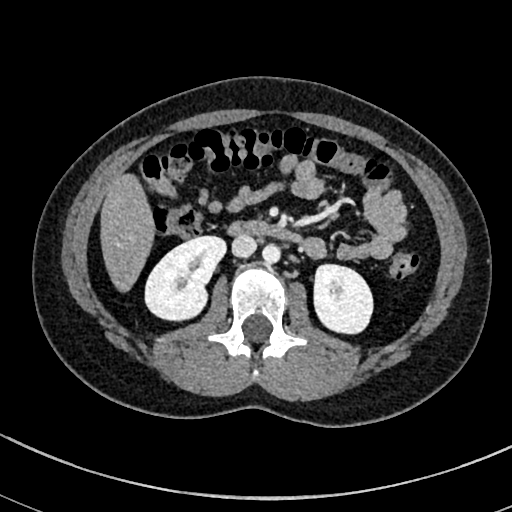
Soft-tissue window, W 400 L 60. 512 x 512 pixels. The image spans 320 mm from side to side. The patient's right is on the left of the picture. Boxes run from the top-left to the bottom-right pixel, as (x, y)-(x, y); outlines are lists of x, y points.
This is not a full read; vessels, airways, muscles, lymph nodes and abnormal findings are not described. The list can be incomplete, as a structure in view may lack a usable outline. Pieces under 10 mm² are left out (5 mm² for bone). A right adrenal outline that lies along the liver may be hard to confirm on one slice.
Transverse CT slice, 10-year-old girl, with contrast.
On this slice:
Liver: outline (127, 172) (135, 175) (145, 196) (152, 215) (154, 233) (139, 275) (129, 290) (121, 292) (113, 285) (104, 263) (100, 244) (100, 216) (111, 185) (120, 175). The small intestine is at (139, 141)-(193, 199); outline (271, 180) (282, 182) (286, 189) (273, 193) (266, 200) (260, 203) (246, 206) (236, 214) (228, 214) (223, 209) (221, 209) (216, 214) (211, 214) (207, 211) (206, 206) (200, 205) (196, 201) (200, 187) (208, 190) (209, 202) (218, 200) (226, 203) (238, 193) (238, 188) (241, 185) (247, 184) (253, 191) (255, 191) (263, 187); outline (284, 154) (293, 155) (300, 162) (303, 160) (309, 160) (314, 164) (316, 169) (316, 177) (325, 181) (323, 193) (318, 198) (307, 200) (293, 194) (290, 189) (290, 185) (296, 174) (293, 171) (290, 171) (285, 175) (282, 175) (277, 168) (277, 164); (302, 236)-(327, 259); outline (381, 162) (386, 163) (391, 169) (390, 186) (401, 192) (407, 206) (409, 215) (407, 235) (393, 244) (391, 254) (385, 258) (367, 257) (342, 261) (335, 254) (339, 243) (358, 245) (370, 241) (376, 234) (376, 230) (363, 214) (362, 196) (367, 190) (362, 185) (361, 179). The right kidney is at outline (208, 235) (221, 238) (225, 242) (226, 251) (206, 284) (207, 301) (203, 309) (195, 316) (179, 321) (169, 321) (154, 315) (144, 301) (146, 280) (153, 267) (179, 244). The large intestine is at (152, 203)-(204, 240); outline (207, 126) (223, 132) (231, 126) (264, 130) (299, 126) (310, 136) (332, 138) (351, 153) (371, 156) (377, 160) (377, 164) (367, 174) (356, 176) (284, 149) (276, 149) (273, 153) (274, 163) (269, 167) (246, 170) (236, 166) (226, 172) (211, 173) (204, 159) (195, 161) (187, 154) (191, 135); (388, 251)-(421, 279). The duodenum is at outline (246, 219) (261, 220) (281, 226) (299, 234) (302, 240) (301, 242) (294, 242) (267, 235) (243, 234) (237, 236) (229, 236) (226, 233) (226, 230) (232, 221). Spinal canal: (242, 314)-(271, 342). The left kidney is at outline (321, 264) (339, 264) (351, 268) (366, 282) (373, 300) (373, 311) (362, 331) (351, 334) (337, 333) (328, 329) (318, 318) (313, 303) (313, 286) (316, 268). Bones: outline (250, 269) (261, 269) (271, 274) (281, 284) (285, 298) (281, 315) (282, 329) (292, 337) (304, 339) (305, 344) (289, 347) (280, 357) (270, 355) (264, 357) (264, 349) (271, 344) (269, 338) (273, 326) (268, 317) (261, 312) (249, 314) (241, 324) (244, 338) (242, 343) (249, 348) (249, 356) (241, 353) (234, 356) (221, 342) (208, 338) (215, 334) (224, 334) (231, 328) (234, 317) (231, 302) (233, 285) (240, 274). The skin surface is at outline (242, 76) (277, 76) (317, 82) (386, 110) (433, 143) (458, 170) (477, 200) (491, 249) (491, 289) (483, 328) (471, 355) (457, 373) (429, 398) (399, 415) (349, 427) (316, 426) (256, 409) (196, 419) (151, 415) (120, 405) (90, 388) (64, 364) (42, 330) (32, 289) (34, 239) (44, 206) (65, 172) (102, 135) (137, 111) (198, 86).